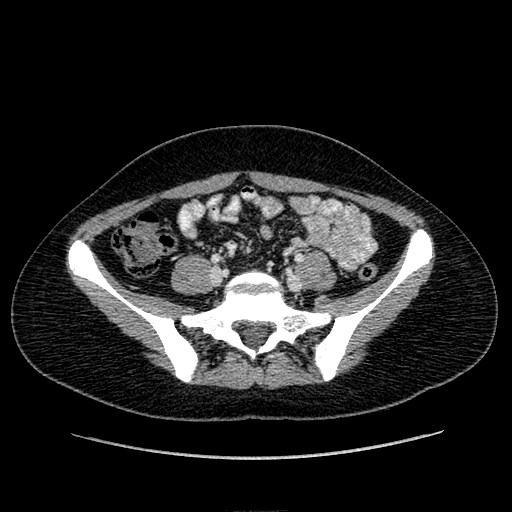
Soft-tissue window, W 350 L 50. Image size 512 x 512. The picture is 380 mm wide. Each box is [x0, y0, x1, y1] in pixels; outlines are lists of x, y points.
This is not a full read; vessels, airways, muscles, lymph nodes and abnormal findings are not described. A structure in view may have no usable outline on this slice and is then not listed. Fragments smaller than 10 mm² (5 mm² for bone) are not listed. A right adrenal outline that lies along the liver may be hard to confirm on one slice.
Pediatric CT, axial slice, 15 y, female, IV and oral contrast given.
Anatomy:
[{"structure": "small bowel", "location": ["outline 247,185 261,196 282,198 314,193 321,198 337,199 342,204 351,201 367,217 377,249 351,270 338,264 322,248 305,249 286,258 283,253 290,240 305,236 298,215 287,207 266,219 268,226 264,228 260,210 246,200 241,202 238,220 234,223 212,223 205,211 197,224 200,230 197,239 190,239 179,230 178,214 189,199 204,203 212,195 223,192 221,202 224,204", "[226, 240, 236, 250]"], "area": "area 39.9 cm²"},
{"structure": "large bowel", "location": ["outline 144,210 157,212 160,220 178,235 179,249 176,254 161,259 159,268 154,275 136,278 124,268 122,259 112,249 109,240 116,227 130,222", "[357, 262, 377, 281]"], "area": "area 19.1 cm²"},
{"structure": "bone", "location": ["outline 77,240 86,245 105,280 125,300 152,315 173,320 176,331 192,347 197,358 188,381 184,381 176,375 176,370 165,352 157,332 144,317 106,289 73,272 69,266 68,255 70,248", "outline 229,291 256,296 264,292 279,292 288,307 313,314 327,313 329,321 307,328 292,342 280,339 271,349 259,352 267,339 277,330 276,324 259,319 234,320 231,329 239,336 243,345 255,352 252,357 228,340 217,339 206,333 201,326 188,326 182,322 183,316 193,316 218,307 225,301", "[229, 272, 277, 285]", "outline 418,230 424,231 430,239 432,256 429,261 406,276 359,321 348,340 335,374 326,380 316,362 316,348 329,334 337,317 354,314 375,301 385,291 401,269 411,239"]},
{"structure": "body surface (skin)", "location": ["outline 250,124 301,128 338,140 373,160 456,224 485,263 497,300 493,338 487,351 472,367 449,383 401,405 366,415 326,421 248,419 198,423 149,419 107,407 52,382 26,360 12,329 12,297 24,265 51,229 115,173 147,150 198,130"]}]